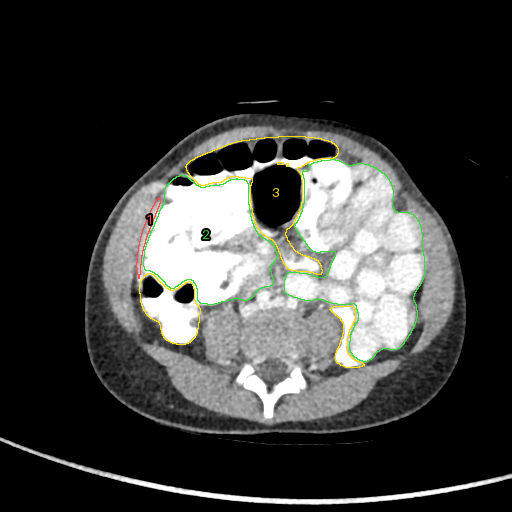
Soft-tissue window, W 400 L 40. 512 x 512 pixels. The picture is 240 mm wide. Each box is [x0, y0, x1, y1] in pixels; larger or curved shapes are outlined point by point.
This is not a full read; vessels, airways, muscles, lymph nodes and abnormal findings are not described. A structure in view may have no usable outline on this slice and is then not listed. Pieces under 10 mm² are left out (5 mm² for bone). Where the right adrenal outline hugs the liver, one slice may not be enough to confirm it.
Axial CT, female aged 4, with contrast.
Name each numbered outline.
1: liver
2: small intestine
3: large intestine
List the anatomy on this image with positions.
- Liver: outline 158,197 160,199 160,203 145,240 141,256 140,274 138,278 136,262 140,236 150,210
- Small intestine: outline 179,175 187,176 201,187 236,178 247,181 253,225 274,245 277,253 270,267 272,285 260,288 247,300 234,298 207,304 197,300 197,289 192,280 187,279 170,288 156,274 144,269 144,249 164,202 164,188; outline 330,159 348,165 364,163 380,170 391,182 393,208 413,214 421,226 424,276 413,297 417,310 415,324 399,348 383,348 367,361 357,359 349,350 350,334 358,319 353,303 337,304 317,298 304,300 284,292 284,279 288,272 323,277 335,255 334,251 312,251 294,227 304,202 302,171 306,171 313,162
- Large intestine: outline 147,273 153,274 171,290 185,282 190,281 192,283 194,299 200,308 200,313 197,333 190,342 176,344 166,340 161,333 159,323 150,318 143,310 140,302 139,286 141,279; outline 278,136 321,138 338,148 333,158 317,159 297,168 302,179 302,202 297,217 285,233 296,251 318,260 321,274 288,269 275,243 260,232 251,208 251,178 231,176 221,182 200,185 185,167 195,157 232,142; outline 333,306 353,306 355,310 355,319 349,330 347,339 347,351 355,360 362,362 364,365 359,367 345,367 336,362 335,353 342,336 343,323 329,309
- Skeleton: outline 246,365 252,367 253,371 250,374 256,375 263,382 268,394 271,394 279,383 290,377 291,372 296,367 300,370 305,382 305,386 301,388 297,393 290,392 282,394 273,405 272,416 270,418 267,418 264,416 264,404 261,398 254,391 247,389 242,383 239,383 237,381 238,376
- Outer skin contour: outline 251,111 328,119 369,134 399,160 448,228 457,250 465,287 463,342 444,385 430,401 410,415 370,429 334,435 204,436 166,427 139,415 119,401 94,370 84,326 86,280 96,240 111,211 149,168 189,134 217,119